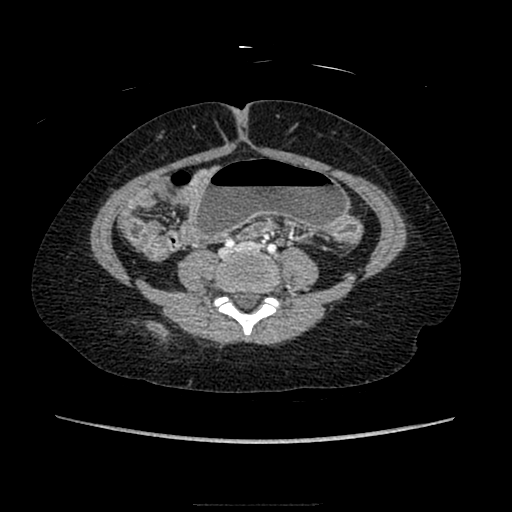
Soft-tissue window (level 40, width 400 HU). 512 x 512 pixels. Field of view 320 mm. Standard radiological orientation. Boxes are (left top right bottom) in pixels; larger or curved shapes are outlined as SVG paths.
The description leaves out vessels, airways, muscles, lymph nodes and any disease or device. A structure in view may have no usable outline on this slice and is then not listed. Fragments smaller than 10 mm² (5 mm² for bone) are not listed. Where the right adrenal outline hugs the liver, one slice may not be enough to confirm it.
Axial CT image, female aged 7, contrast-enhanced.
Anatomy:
| Label | Position |
|---|---|
| Large intestine | (119 212 159 255); outline M245 158L287 162L317 170L334 179L349 199L348 212L363 225L358 243L353 247L346 245L319 229L274 214L256 215L218 238L198 237L193 230V219L206 182L224 164Z |
| Small intestine | outline M214 165L216 167L207 176L201 187L191 220L193 234L201 240L212 243L181 247L161 261L151 260L150 257L155 250L158 238L169 231L178 230L188 219V212L183 207L171 205L160 198L153 206L146 209L139 207L124 209L123 204L143 186L160 176L187 167Z; outline M258 221L273 222L283 226L287 230L286 231L281 229H275L257 238L249 240H241L236 237V234L240 230Z |
| Bones | outline M221 297H226L227 300L241 314L247 315L254 314L259 310L266 302V298H273L277 301L278 304L274 307L275 311L273 313L259 319L252 326L249 334H246L241 324L235 318L219 310V306L215 304V301Z |
| Skin surface | outline M259 100L301 102L336 114L372 134L403 162L440 210L457 247L460 280L451 310L441 321L420 334L413 355L402 368L379 381L357 387L270 393H207L126 379L99 369L52 331L34 305L32 270L38 248L52 220L104 155L145 122L191 104L220 102L240 106Z |